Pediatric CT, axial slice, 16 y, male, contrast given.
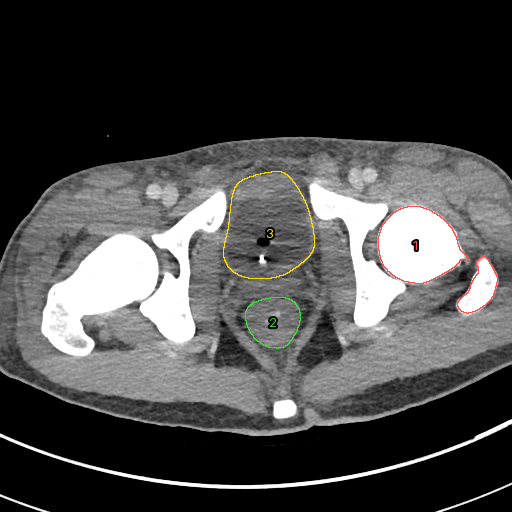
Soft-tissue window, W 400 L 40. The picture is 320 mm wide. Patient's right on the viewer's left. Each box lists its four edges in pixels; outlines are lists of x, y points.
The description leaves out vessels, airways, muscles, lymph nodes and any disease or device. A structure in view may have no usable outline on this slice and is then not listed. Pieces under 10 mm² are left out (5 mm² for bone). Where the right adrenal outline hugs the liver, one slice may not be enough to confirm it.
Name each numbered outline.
1: head of the left femur
2: rectum
3: bladder
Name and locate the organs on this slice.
Bladder: outline (271, 171) (287, 174) (303, 196) (313, 227) (314, 247) (303, 262) (283, 275) (248, 278) (233, 272) (223, 257) (231, 197) (234, 187) (242, 179)
Rectum: left=245, top=297, right=300, bottom=348
Upper right femur: outline (117, 235) (139, 239) (151, 249) (157, 270) (153, 288) (148, 295) (120, 306) (95, 313) (85, 312) (79, 323) (93, 340) (93, 347) (85, 355) (65, 352) (42, 333) (49, 292) (53, 286) (68, 280) (102, 243)
Head of the left femur: outline (407, 206) (423, 207) (443, 218) (452, 228) (459, 248) (469, 261) (461, 259) (448, 271) (423, 283) (403, 281) (387, 271) (380, 259) (378, 235) (385, 220) (396, 210); outline (482, 256) (485, 256) (488, 259) (497, 276) (495, 290) (493, 296) (485, 305) (475, 311) (466, 313) (458, 308) (457, 302) (468, 291) (473, 278) (478, 272) (476, 261)
Remaining bones: outline (217, 191) (221, 191) (225, 197) (222, 222) (212, 232) (201, 228) (195, 230) (188, 241) (188, 304) (195, 329) (188, 340) (176, 343) (168, 339) (140, 311) (141, 303) (159, 288) (165, 272) (176, 279) (180, 275) (178, 259) (167, 248) (159, 247) (152, 236) (172, 228); left=273, top=400, right=295, bottom=418; outline (313, 183) (360, 202) (384, 203) (387, 206) (385, 215) (367, 231) (361, 251) (367, 262) (373, 261) (386, 275) (400, 280) (405, 289) (394, 297) (386, 314) (372, 326) (359, 326) (354, 320) (356, 279) (348, 228) (340, 217) (322, 219) (316, 214) (310, 193) (310, 185)
Body surface (skin): outline (281, 136) (444, 144) (475, 152) (510, 174) (509, 368) (451, 395) (396, 415) (363, 423) (324, 425) (274, 437) (198, 431) (114, 417) (67, 403) (1, 374) (1, 250) (50, 186) (70, 174) (102, 164) (164, 156) (220, 142)